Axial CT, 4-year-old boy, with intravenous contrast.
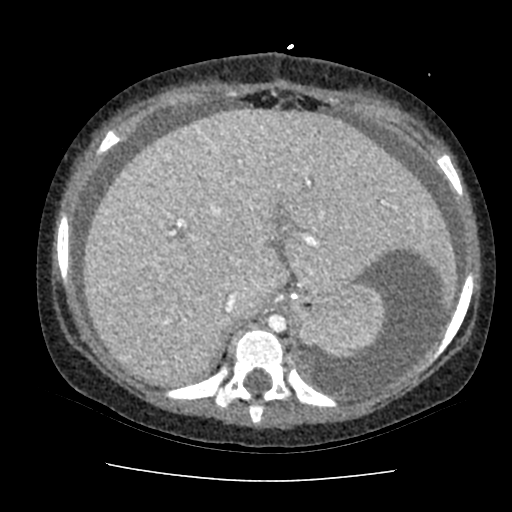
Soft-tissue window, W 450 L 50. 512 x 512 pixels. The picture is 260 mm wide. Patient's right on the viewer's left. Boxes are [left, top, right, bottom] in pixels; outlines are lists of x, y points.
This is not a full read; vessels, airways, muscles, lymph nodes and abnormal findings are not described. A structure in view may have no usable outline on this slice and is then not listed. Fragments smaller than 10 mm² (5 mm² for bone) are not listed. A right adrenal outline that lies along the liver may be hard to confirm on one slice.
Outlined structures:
| Label | Position |
|---|---|
| Liver | outline 235,109 315,112 331,116 360,131 407,168 437,203 451,240 456,290 450,309 446,313 442,309 439,283 433,267 411,251 388,250 344,286 317,294 303,289 292,271 284,243 276,241 273,246 289,274 288,281 258,316 235,321 224,330 211,365 200,379 160,384 139,377 122,366 100,340 85,301 84,245 96,208 121,170 153,140 198,118; 164.9 cm² |
| Spinal canal | [248, 372, 268, 391] |
| Stomach | outline 354,283 372,288 383,299 383,324 372,344 367,348 342,348 309,346 304,343 298,337 300,319 288,305 290,295 296,293 323,296 338,292; 12.6 cm² |
| Spleen | [319, 348, 363, 358] |
| Bones | [57, 217, 68, 278]; [99, 131, 119, 151]; outline 253,330 269,332 278,341 282,352 280,363 283,370 282,379 289,393 287,395 280,399 266,400 264,394 272,387 272,378 262,367 257,366 246,373 242,382 250,396 247,399 232,398 223,407 216,402 217,391 213,395 192,399 174,398 168,395 172,390 199,383 225,368 227,373 217,387 223,389 234,376 237,343 247,332; [250, 406, 262, 422]; outline 293,369 306,384 317,392 331,399 335,404 332,406 319,406 311,403 302,402 297,396 295,389 288,380 289,374; outline 469,276 471,276 472,279 472,291 463,319 450,341 435,356 435,354 442,344 448,326 459,302 464,284; outline 444,155 446,155 449,158 457,174 461,186 460,194 452,185 437,162 |
| Skin surface | outline 261,52 288,53 349,66 383,78 420,99 442,119 464,150 483,194 493,235 495,287 489,328 479,361 464,386 448,400 383,429 307,447 253,448 205,443 163,433 116,414 77,392 63,378 48,351 38,311 36,259 44,203 65,152 87,121 117,94 159,72 204,60 |